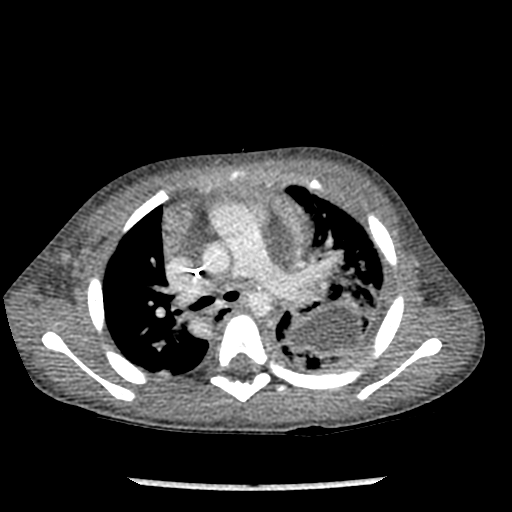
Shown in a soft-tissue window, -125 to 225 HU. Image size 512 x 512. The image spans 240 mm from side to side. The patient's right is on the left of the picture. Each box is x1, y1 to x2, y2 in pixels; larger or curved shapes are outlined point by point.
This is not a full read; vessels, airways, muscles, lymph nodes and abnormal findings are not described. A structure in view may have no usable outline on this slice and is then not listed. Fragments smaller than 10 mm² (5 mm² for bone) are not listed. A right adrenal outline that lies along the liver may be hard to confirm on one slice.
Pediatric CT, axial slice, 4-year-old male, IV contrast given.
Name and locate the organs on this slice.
- Right lung: outline [156, 209, 161, 212, 161, 268, 153, 255, 148, 262, 154, 270, 162, 273, 163, 280, 145, 283, 141, 287, 167, 297, 166, 305, 157, 305, 152, 299, 148, 299, 145, 305, 153, 309, 157, 320, 168, 320, 165, 326, 168, 336, 164, 334, 149, 345, 160, 353, 171, 340, 178, 344, 179, 338, 186, 334, 207, 344, 196, 364, 178, 372, 173, 371, 172, 365, 149, 368, 143, 362, 130, 359, 114, 339, 106, 318, 104, 280, 108, 266, 124, 237]
- Thymus: outline [183, 199, 190, 199, 194, 201, 195, 205, 193, 216, 176, 252, 169, 262, 166, 263, 164, 260, 163, 243, 164, 211, 168, 205]
- Heart: outline [220, 196, 258, 200, 282, 217, 294, 244, 296, 270, 291, 276, 260, 288, 235, 288, 217, 281, 202, 269, 199, 259, 201, 218, 210, 203]
- Esophagus: outline [222, 304, 235, 305, 237, 306, 237, 310, 222, 325, 214, 327, 207, 320, 208, 314, 214, 308]
- Spinal canal: outline [239, 354, 245, 354, 251, 360, 252, 370, 249, 375, 236, 376, 232, 375, 228, 371, 228, 364, 230, 360]
- Left lung: outline [290, 186, 301, 186, 328, 200, 359, 222, 377, 250, 381, 262, 383, 279, 378, 288, 369, 286, 366, 289, 367, 293, 362, 289, 364, 286, 342, 267, 343, 254, 340, 249, 332, 249, 329, 245, 316, 247, 312, 244, 314, 236, 312, 223, 304, 210, 287, 193]
- Skeleton: outline [47, 332, 53, 332, 56, 334, 62, 340, 67, 348, 87, 368, 96, 375, 110, 383, 129, 390, 134, 396, 130, 400, 117, 398, 68, 355, 63, 352, 46, 347, 42, 341, 42, 337]; outline [93, 279, 96, 279, 99, 282, 102, 295, 103, 320, 101, 328, 99, 330, 96, 328, 91, 319, 88, 307, 87, 293, 90, 283]; outline [107, 352, 113, 352, 119, 355, 135, 367, 143, 375, 145, 380, 144, 382, 134, 383, 128, 381, 121, 376, 109, 362]; outline [160, 191, 163, 191, 167, 198, 152, 208, 130, 227, 124, 230, 126, 222, 132, 214]; outline [261, 373, 265, 373, 269, 376, 268, 382, 244, 401, 239, 400, 235, 396, 211, 382, 211, 379, 213, 377, 220, 376, 227, 379, 230, 382, 239, 381, 241, 383, 246, 382, 251, 384, 255, 377]; outline [239, 315, 243, 315, 250, 319, 257, 328, 261, 345, 266, 356, 265, 361, 261, 364, 254, 361, 242, 351, 238, 352, 232, 357, 226, 365, 223, 366, 220, 363, 219, 352, 226, 327, 233, 318]; x1=231 y1=172 x2=239 y2=178; outline [271, 363, 292, 372, 305, 375, 341, 374, 348, 371, 357, 371, 359, 372, 359, 374, 350, 382, 335, 388, 312, 389, 294, 385, 278, 376, 272, 370]; x1=310 y1=180 x2=319 y2=187; outline [432, 338, 438, 339, 441, 343, 441, 347, 437, 352, 429, 356, 420, 357, 408, 364, 397, 375, 375, 389, 365, 398, 360, 399, 358, 397, 358, 394, 365, 387, 378, 382, 388, 376, 406, 361, 424, 342]; outline [370, 216, 376, 218, 389, 234, 396, 257, 396, 261, 394, 264, 392, 264, 386, 258, 384, 253, 375, 241, 369, 227, 368, 218]; outline [400, 296, 403, 300, 403, 310, 399, 325, 387, 347, 379, 355, 375, 356, 374, 346, 377, 333, 388, 310, 394, 301]
- Outer skin contour: outline [290, 146, 314, 146, 348, 154, 375, 170, 399, 195, 479, 312, 484, 333, 483, 349, 479, 361, 463, 381, 425, 405, 359, 427, 304, 429, 270, 435, 189, 433, 130, 425, 61, 402, 36, 384, 16, 344, 4, 299, 16, 278, 84, 202, 119, 176, 159, 160]